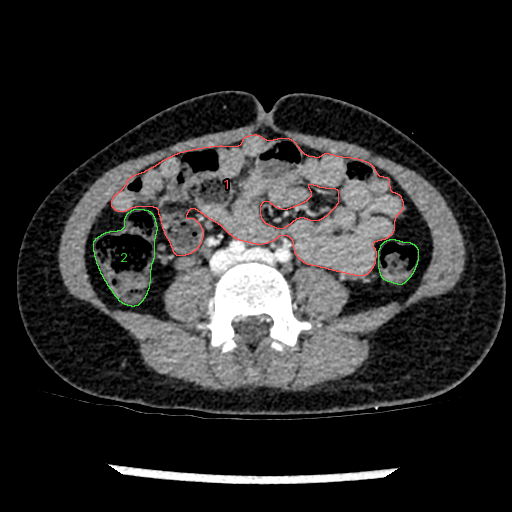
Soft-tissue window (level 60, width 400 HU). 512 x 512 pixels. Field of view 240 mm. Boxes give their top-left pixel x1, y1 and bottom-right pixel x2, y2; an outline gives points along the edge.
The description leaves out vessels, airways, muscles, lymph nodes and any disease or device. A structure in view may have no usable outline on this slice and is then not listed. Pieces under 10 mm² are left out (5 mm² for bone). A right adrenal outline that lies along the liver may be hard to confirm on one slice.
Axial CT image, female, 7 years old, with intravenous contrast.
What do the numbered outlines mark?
1: small bowel
2: large bowel
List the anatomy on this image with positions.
- Small bowel: outline [254, 134, 267, 140, 289, 138, 309, 156, 329, 153, 360, 159, 370, 163, 380, 176, 389, 179, 390, 189, 401, 196, 403, 208, 395, 218, 392, 234, 373, 243, 375, 263, 367, 274, 354, 275, 307, 264, 295, 254, 293, 242, 286, 235, 262, 244, 236, 239, 194, 208, 186, 217, 194, 218, 200, 224, 203, 231, 201, 243, 191, 253, 176, 255, 155, 207, 136, 206, 117, 211, 111, 206, 113, 196, 131, 176, 162, 160, 197, 148, 237, 146, 244, 137] with a hole [309, 184, 338, 191, 338, 202, 325, 216, 318, 220, 299, 217, 283, 228, 262, 219, 260, 206, 264, 201, 281, 209, 293, 207, 311, 196]
- Large bowel: outline [133, 209, 150, 211, 155, 218, 157, 230, 149, 288, 143, 300, 138, 305, 131, 306, 119, 301, 104, 280, 94, 256, 93, 241, 105, 232, 120, 230, 124, 226, 126, 214]; outline [389, 239, 410, 242, 418, 249, 418, 260, 415, 269, 411, 276, 402, 284, 393, 283, 383, 279, 379, 272, 378, 250, 380, 245]
- Bone: outline [247, 263, 270, 266, 285, 281, 294, 317, 309, 325, 299, 332, 292, 345, 283, 344, 279, 349, 274, 347, 274, 339, 270, 333, 273, 320, 265, 313, 237, 316, 232, 320, 234, 346, 231, 349, 225, 351, 220, 345, 212, 343, 209, 304, 221, 279, 234, 267]
- Body surface (skin): outline [222, 91, 243, 92, 263, 102, 273, 102, 293, 94, 316, 94, 358, 106, 416, 142, 471, 194, 497, 238, 508, 278, 508, 296, 491, 347, 463, 381, 445, 393, 423, 401, 343, 414, 220, 415, 145, 407, 95, 397, 68, 384, 43, 360, 24, 327, 16, 282, 20, 247, 35, 212, 68, 174, 144, 120, 185, 100]